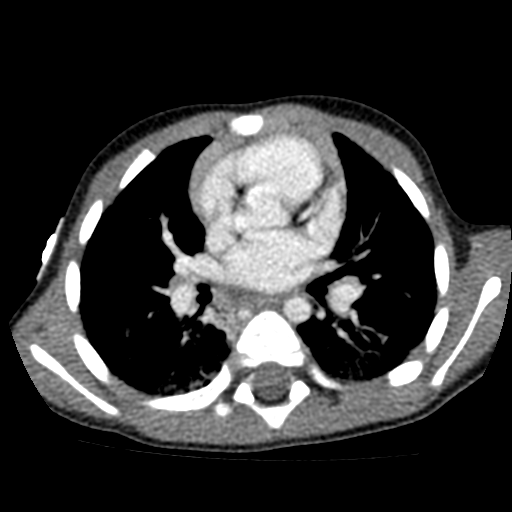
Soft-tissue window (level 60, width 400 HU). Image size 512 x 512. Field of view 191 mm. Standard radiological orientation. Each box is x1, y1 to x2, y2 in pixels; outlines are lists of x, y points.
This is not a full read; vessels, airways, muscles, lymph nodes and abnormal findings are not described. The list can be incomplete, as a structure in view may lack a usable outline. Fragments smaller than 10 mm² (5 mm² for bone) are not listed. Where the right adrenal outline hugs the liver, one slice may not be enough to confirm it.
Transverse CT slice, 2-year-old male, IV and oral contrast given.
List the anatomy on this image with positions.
| Structure | Location |
|---|---|
| Spinal canal | x1=252 y1=363 x2=289 y2=400 |
| Right lung | outline [202, 137, 208, 141, 194, 158, 185, 187, 191, 213, 203, 231, 201, 248, 188, 253, 178, 245, 169, 227, 170, 216, 162, 210, 157, 217, 159, 239, 171, 255, 172, 273, 164, 285, 152, 283, 148, 286, 167, 300, 168, 314, 179, 332, 175, 355, 157, 378, 141, 381, 136, 377, 137, 361, 115, 370, 91, 341, 82, 315, 82, 264, 102, 217, 129, 184, 166, 149] |
| Left lung | x1=300 y1=324 x2=310 y2=335; outline [336, 135, 345, 137, 361, 149, 393, 178, 431, 237, 435, 296, 431, 318, 421, 338, 399, 356, 389, 356, 384, 352, 389, 337, 362, 323, 354, 305, 371, 282, 381, 279, 384, 274, 375, 271, 364, 280, 356, 273, 342, 270, 364, 259, 372, 249, 368, 246, 360, 248, 369, 238, 361, 231, 348, 250, 341, 252, 338, 249, 347, 218, 349, 188, 334, 140] |
| Heart | outline [279, 131, 306, 136, 325, 160, 343, 202, 344, 214, 339, 232, 323, 263, 293, 287, 258, 291, 224, 285, 212, 276, 204, 256, 206, 227, 197, 211, 202, 182, 208, 170, 229, 152] |
| Thymus | outline [223, 135, 239, 136, 242, 138, 243, 141, 239, 145, 228, 150, 216, 158, 209, 165, 201, 178, 197, 194, 195, 197, 193, 197, 190, 193, 190, 181, 196, 160, 200, 153, 208, 145]; outline [296, 124, 308, 124, 318, 126, 330, 133, 343, 178, 340, 182, 337, 180, 328, 161, 315, 141, 307, 134, 296, 129, 294, 127] |
| Esophagus | x1=249 y1=295 x2=281 y2=309 |
| Bones | outline [33, 344, 37, 345, 51, 356, 80, 385, 96, 397, 115, 408, 117, 412, 115, 414, 112, 414, 103, 410, 69, 382, 39, 362, 34, 357, 30, 349, 30, 346]; x1=65 y1=261 x2=79 y2=311; outline [76, 334, 87, 341, 103, 362, 107, 370, 107, 381, 99, 379, 92, 373, 84, 363, 75, 347, 73, 337]; x1=79 y1=200 x2=102 y2=243; outline [146, 149, 154, 157, 123, 187, 120, 187, 120, 182, 128, 168, 135, 159]; outline [224, 365, 227, 366, 229, 371, 229, 382, 210, 403, 203, 407, 198, 409, 176, 411, 155, 408, 147, 403, 159, 398, 187, 394, 204, 388, 219, 374]; x1=217 y1=405 x2=226 y2=414; x1=231 y1=115 x2=263 y2=135; outline [295, 381, 301, 381, 308, 388, 309, 392, 294, 406, 278, 427, 270, 426, 264, 418, 250, 405, 239, 402, 234, 398, 234, 395, 239, 385, 245, 382, 250, 387, 250, 391, 253, 396, 253, 403, 259, 408, 284, 406, 291, 401, 289, 396, 290, 390, 292, 384]; outline [265, 311, 275, 312, 289, 325, 299, 342, 299, 349, 303, 354, 301, 364, 283, 365, 272, 360, 263, 361, 255, 366, 242, 363, 241, 360, 247, 356, 244, 353, 240, 353, 236, 345, 248, 323]; x1=312 y1=369 x2=335 y2=386; x1=388 y1=361 x2=422 y2=386; outline [395, 168, 405, 174, 421, 192, 429, 213, 426, 217, 415, 206, 408, 194, 399, 183, 394, 173]; x1=426 y1=308 x2=448 y2=351; outline [494, 276, 499, 278, 500, 280, 501, 284, 499, 292, 486, 304, 480, 313, 471, 333, 462, 348, 448, 366, 441, 382, 438, 385, 433, 385, 432, 380, 435, 374, 452, 354, 468, 328, 475, 313, 485, 283, 491, 277]; x1=434 y1=245 x2=449 y2=294 |
| Skin surface | outline [299, 94, 347, 98, 390, 116, 419, 142, 446, 197, 458, 212, 471, 220, 510, 227, 511, 274, 507, 300, 510, 310, 481, 373, 437, 410, 407, 425, 342, 441, 258, 453, 157, 448, 84, 427, 60, 415, 42, 396, 22, 359, 14, 336, 14, 319, 34, 282, 46, 244, 87, 166, 114, 137, 158, 112, 191, 104, 246, 102] |